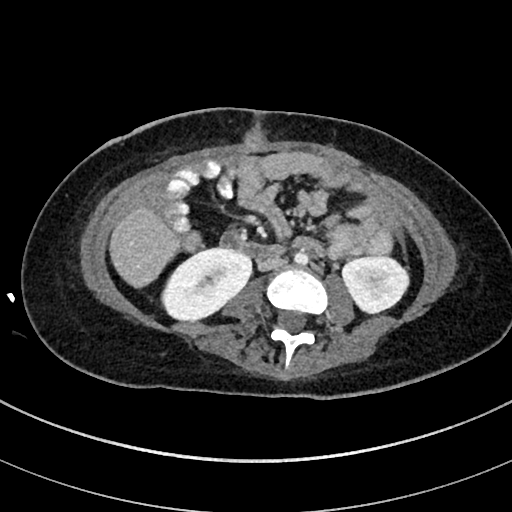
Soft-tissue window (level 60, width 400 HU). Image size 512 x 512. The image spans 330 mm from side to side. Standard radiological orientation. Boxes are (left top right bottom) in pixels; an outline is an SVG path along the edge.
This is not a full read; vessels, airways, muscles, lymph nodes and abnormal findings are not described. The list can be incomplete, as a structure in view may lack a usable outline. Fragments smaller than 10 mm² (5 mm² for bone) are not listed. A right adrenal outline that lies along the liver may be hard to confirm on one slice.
Axial CT, boy aged 13, with contrast.
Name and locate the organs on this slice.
Liver at outline M140 207L147 208L155 214L175 235L180 245L149 283L137 287L131 285L115 267L110 252V240L116 225Z. Right kidney at outline M216 248L233 250L245 255L251 261L248 280L235 295L206 317L181 320L171 316L162 302V293L170 276L186 260Z. The small intestine is at outline M289 151L318 156L354 177L364 190L351 192L345 187L329 188L324 213L315 217L307 211L300 216L297 210L300 202L298 191L302 189L309 193L318 190L320 181L308 173H293L282 180L267 177L262 189L275 182L281 185L274 201L292 230L290 237L278 242L274 227L264 214L239 204L236 177L231 183L233 196L230 199L218 192V180L226 171L222 165L214 178L200 175L197 184L192 185L181 199L189 208L186 217L190 227L198 231L202 239L194 252L182 249V242L164 217V193L179 169L205 158L267 156Z; outline M365 200L390 231L393 244L391 252L377 255L363 253L335 260L330 258L327 254L329 246L326 236L327 229L321 223L322 220L336 213L341 216L340 220L342 222L359 225L360 220L348 217L346 211L349 208L358 206Z. The duodenum is at outline M229 229L237 231L243 240L246 242L262 245L281 244L286 249L283 252L276 255L255 258L237 249L223 247L219 244V240L222 234Z; outline M298 236H307L313 238L325 249V251L319 254L314 249L306 245L292 247V241Z. The left kidney is at outline M363 257L391 258L403 268L408 277L407 286L401 297L389 307L375 313L366 312L358 306L350 295L342 277V268L347 262Z. Bones: (268 271 327 313); outline M276 329H283L292 336L300 334L302 332L310 333L313 335L314 340L310 344H298L291 354L289 363L286 365L285 344L280 339L275 340L271 337L272 332Z. The skin surface is at outline M215 107L300 112L357 122L390 134L440 166L483 205L510 239V333L483 354L435 377L381 393L328 400L126 387L88 375L60 359L38 338L27 315L20 284L24 249L44 204L66 176L107 141L160 118Z.